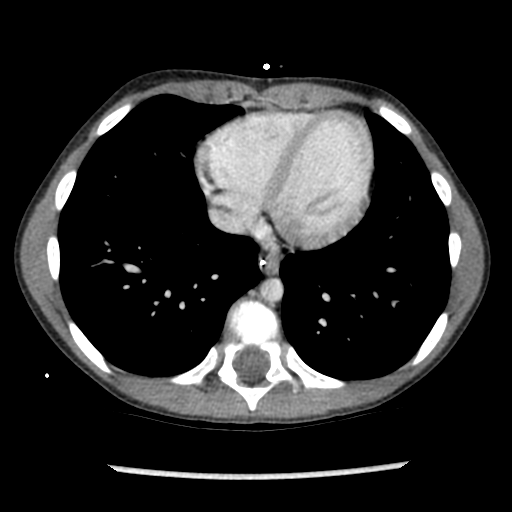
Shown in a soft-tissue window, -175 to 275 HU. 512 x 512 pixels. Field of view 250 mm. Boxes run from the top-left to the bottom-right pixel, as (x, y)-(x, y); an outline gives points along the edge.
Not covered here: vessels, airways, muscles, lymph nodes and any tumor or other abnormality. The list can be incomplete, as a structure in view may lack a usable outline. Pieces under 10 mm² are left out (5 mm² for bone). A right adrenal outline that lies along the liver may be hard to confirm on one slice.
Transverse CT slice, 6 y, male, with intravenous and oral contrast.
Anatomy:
Spinal canal: (234, 349)-(269, 382)
Right lung: outline (163, 94) (196, 104) (240, 108) (238, 113) (204, 133) (189, 149) (190, 155) (180, 149) (177, 151) (182, 158) (191, 161) (209, 223) (225, 234) (244, 236) (257, 247) (256, 263) (260, 277) (230, 303) (215, 342) (198, 363) (178, 373) (145, 375) (113, 363) (70, 314) (60, 285) (58, 227) (78, 171) (98, 139) (135, 108) with a hole (102, 256) (114, 259) (117, 263) (89, 267) (91, 263) (98, 261) with a hole (121, 261) (139, 265) (144, 273) (127, 274) (119, 264)
Left lung: outline (369, 114) (382, 118) (411, 143) (443, 205) (447, 218) (449, 288) (443, 308) (406, 361) (375, 377) (341, 379) (310, 366) (288, 340) (282, 323) (286, 286) (280, 267) (289, 254) (315, 252) (339, 242) (366, 215) (380, 171) (376, 165) (374, 136) (366, 118) with a hole (388, 265) (398, 270) (387, 274) (383, 269) with a hole (323, 291) (331, 295) (329, 303) (321, 298)
Heart: outline (323, 110) (356, 114) (368, 128) (373, 143) (372, 170) (365, 201) (355, 219) (342, 232) (312, 245) (284, 243) (220, 215) (207, 204) (198, 182) (196, 160) (198, 148) (208, 134) (231, 120) (255, 112)
Esophagus: (258, 249)-(278, 275)
Bones: (47, 238)-(59, 278); outline (72, 171) (75, 173) (75, 178) (72, 187) (63, 205) (60, 208) (58, 208) (55, 204) (56, 189) (62, 178); outline (71, 324) (73, 324) (79, 329) (101, 355) (108, 371) (104, 371) (98, 367) (80, 349) (74, 341) (71, 334); (97, 105)-(129, 133); outline (212, 348) (214, 348) (217, 352) (215, 364) (210, 370) (203, 375) (198, 383) (182, 384) (174, 380) (199, 365) (206, 358); outline (229, 344) (240, 344) (242, 346) (234, 353) (234, 356) (231, 361) (232, 367) (236, 373) (236, 383) (239, 386) (248, 388) (270, 386) (269, 389) (257, 401) (255, 408) (252, 410) (249, 408) (243, 396) (225, 383) (218, 373) (224, 363) (224, 349); outline (246, 302) (260, 303) (274, 315) (277, 325) (276, 331) (274, 335) (272, 337) (270, 336) (266, 341) (275, 342) (279, 346) (281, 365) (289, 374) (290, 379) (278, 380) (276, 382) (269, 381) (266, 377) (270, 368) (269, 353) (263, 350) (258, 344) (245, 343) (243, 337) (237, 331) (237, 325) (232, 321) (233, 315) (240, 308) (241, 304); outline (290, 347) (293, 349) (298, 357) (311, 369) (324, 376) (335, 379) (341, 384) (338, 387) (333, 388) (306, 387) (299, 375) (287, 364) (286, 354) (288, 348); (380, 107)-(410, 133); outline (443, 314) (446, 316) (446, 325) (440, 338) (423, 359) (417, 363) (414, 363) (414, 360) (418, 355) (422, 344) (432, 330) (439, 317); (432, 173)-(451, 204); (449, 233)-(461, 265)
Skin surface: outline (159, 70) (208, 70) (244, 76) (321, 76) (353, 80) (384, 90) (414, 115) (440, 148) (475, 204) (485, 228) (490, 255) (487, 284) (475, 313) (455, 344) (429, 372) (392, 399) (358, 414) (310, 424) (233, 425) (177, 419) (133, 407) (103, 388) (58, 348) (38, 322) (18, 283) (14, 265) (18, 227) (42, 180) (84, 123) (124, 84)